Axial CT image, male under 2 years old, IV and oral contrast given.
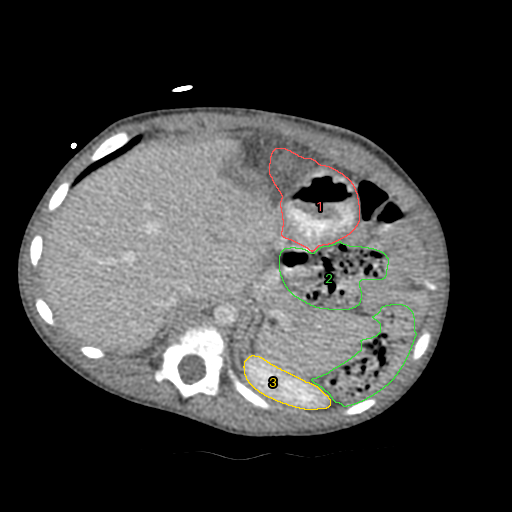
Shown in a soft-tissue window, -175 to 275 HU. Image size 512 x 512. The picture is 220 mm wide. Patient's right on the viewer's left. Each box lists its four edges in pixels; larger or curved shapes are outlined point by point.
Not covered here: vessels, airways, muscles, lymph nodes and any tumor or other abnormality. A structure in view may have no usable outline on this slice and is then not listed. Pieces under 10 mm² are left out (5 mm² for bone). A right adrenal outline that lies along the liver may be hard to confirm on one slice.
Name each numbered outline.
1: stomach
2: large bowel
3: left kidney
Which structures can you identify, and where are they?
- Vertebral canal: outline (189, 355) (198, 355) (201, 358) (204, 366) (204, 375) (203, 377) (193, 383) (187, 384) (182, 380) (178, 367) (182, 359)
- Right lung: outline (136, 137) (139, 137) (139, 140) (130, 148) (87, 172) (92, 166) (120, 149)
- Liver: outline (214, 139) (230, 139) (239, 145) (235, 154) (217, 169) (216, 175) (234, 188) (254, 193) (277, 217) (276, 232) (257, 277) (227, 295) (192, 292) (180, 296) (167, 309) (149, 345) (136, 353) (117, 352) (68, 332) (48, 301) (40, 265) (48, 228) (69, 195) (89, 177) (143, 144) (188, 145)
- Spleen: outline (330, 311) (364, 316) (377, 323) (379, 328) (373, 335) (362, 337) (358, 341) (358, 349) (347, 358) (312, 376) (297, 373) (255, 351) (254, 342) (260, 331) (290, 334); outline (372, 290) (425, 290) (429, 294) (429, 302) (421, 327) (418, 329) (416, 326) (416, 318) (413, 309) (404, 303) (386, 302) (383, 303) (375, 312) (370, 314) (366, 313) (363, 309) (362, 299) (367, 292)
- Stomach: outline (275, 148) (285, 148) (304, 158) (311, 158) (337, 170) (351, 181) (358, 198) (359, 221) (349, 234) (332, 243) (319, 245) (312, 251) (281, 235) (282, 196) (269, 174) (270, 156)
- Pancreas: outline (278, 286) (282, 287) (293, 297) (319, 311) (319, 313) (297, 329) (287, 330) (283, 328) (275, 321) (272, 314) (271, 289)
- Small bowel: outline (359, 177) (373, 180) (387, 191) (415, 226) (425, 253) (425, 273) (417, 287) (363, 290) (364, 281) (386, 279) (390, 258) (378, 247) (344, 241) (357, 229) (361, 221) (361, 205) (356, 187)
- Large bowel: outline (339, 241) (383, 252) (388, 258) (385, 277) (362, 279) (359, 282) (360, 302) (349, 309) (319, 308) (294, 296) (280, 275) (280, 252) (284, 248) (295, 247) (313, 253) (322, 246); outline (390, 304) (407, 306) (414, 317) (416, 335) (403, 365) (387, 385) (366, 399) (347, 406) (335, 402) (311, 379) (327, 373) (353, 356) (361, 349) (360, 340) (375, 336) (380, 331) (380, 324) (372, 316) (382, 306)
- Left adrenal: left=248, top=313, right=261, bottom=339
- Left kidney: outline (251, 355) (259, 356) (278, 368) (317, 386) (328, 396) (330, 405) (326, 408) (304, 409) (282, 403) (259, 392) (248, 382) (244, 374) (244, 361)
- Bone: left=30, top=236, right=42, bottom=265; left=36, top=299, right=53, bottom=323; left=49, top=183, right=68, bottom=210; left=81, top=346, right=102, bottom=358; left=92, top=133, right=127, bottom=159; outline (201, 328) (213, 328) (223, 342) (222, 351) (219, 354) (222, 364) (219, 369) (217, 389) (214, 394) (199, 391) (185, 396) (169, 379) (165, 377) (158, 381) (156, 374) (163, 368) (164, 354) (167, 349) (174, 344) (180, 344) (181, 338) (190, 330) with a hole (187, 353) (197, 353) (204, 359) (206, 365) (206, 375) (191, 385) (182, 382) (177, 370) (177, 364); left=235, top=381, right=268, bottom=407; left=346, top=399, right=374, bottom=414; left=414, top=333, right=429, bottom=358
- Body surface (skin): outline (182, 108) (261, 110) (349, 130) (387, 154) (430, 206) (439, 223) (447, 255) (445, 314) (425, 366) (405, 392) (382, 411) (353, 425) (324, 433) (237, 433) (135, 401) (87, 379) (66, 364) (34, 328) (20, 294) (18, 262) (26, 229) (55, 178) (88, 143) (114, 123) (137, 114)